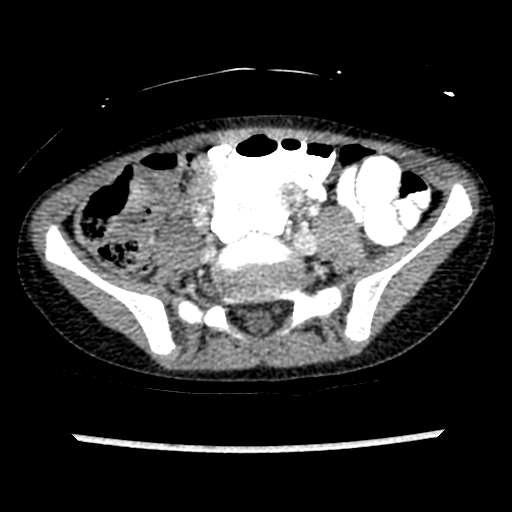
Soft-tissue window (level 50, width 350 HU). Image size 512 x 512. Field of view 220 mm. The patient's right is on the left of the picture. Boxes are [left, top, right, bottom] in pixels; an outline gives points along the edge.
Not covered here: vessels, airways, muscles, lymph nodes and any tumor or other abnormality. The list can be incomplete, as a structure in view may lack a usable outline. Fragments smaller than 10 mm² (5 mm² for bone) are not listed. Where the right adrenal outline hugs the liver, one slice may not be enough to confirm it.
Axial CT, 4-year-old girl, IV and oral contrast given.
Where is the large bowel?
Outline 127,163 141,166 149,196 161,218 158,266 153,272 140,277 121,275 96,262 76,240 72,225 74,212 82,199; outline 286,182 294,182 302,186 306,199 305,206 302,210 296,212 286,212 278,203 276,199 276,191 281,184; outline 350,142 368,144 375,147 377,151 362,157 348,165 334,182 328,183 326,179 335,161 337,150 344,144; [364, 241, 386, 261].
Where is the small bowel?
Outline 247,134 277,134 333,143 333,159 323,179 327,192 325,202 320,204 312,200 305,187 294,179 282,181 274,192 275,201 287,214 282,233 256,229 229,241 211,233 203,234 188,217 170,218 160,211 140,164 142,157; outline 375,153 389,155 411,166 424,176 431,189 430,199 417,224 395,245 372,239 354,214 342,207 336,198 336,188 343,172.
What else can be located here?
Bone: outline 52,226 56,227 71,252 91,272 116,287 154,297 162,303 174,345 168,353 160,354 152,350 141,324 124,303 85,277 46,258 46,235; [179, 302, 201, 322]; [204, 306, 227, 329]; outline 257,234 279,242 287,248 288,259 272,263 246,263 239,266 237,269 223,268 218,263 219,255 224,248 229,245 241,243 250,236; outline 334,287 340,293 340,301 335,308 327,314 314,315 295,325 292,325 294,300 280,297 279,296 284,291 287,293 298,290 306,296 314,297 322,290; outline 455,184 459,184 464,189 469,200 471,213 430,242 390,277 379,296 370,322 369,334 365,339 357,341 347,336 345,333 347,316 352,307 357,283 398,262 426,237 445,208
Body surface (skin): outline 256,115 303,115 332,120 438,148 469,164 483,181 491,199 494,236 481,274 454,312 418,345 377,367 338,377 271,384 219,385 150,377 104,363 69,343 32,304 18,272 18,237 24,218 36,199 66,176 176,126 208,118